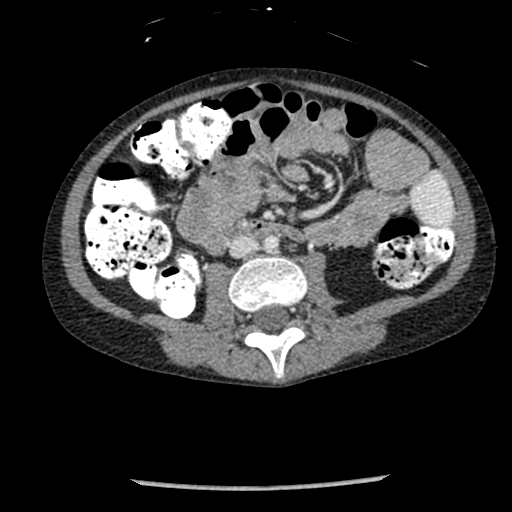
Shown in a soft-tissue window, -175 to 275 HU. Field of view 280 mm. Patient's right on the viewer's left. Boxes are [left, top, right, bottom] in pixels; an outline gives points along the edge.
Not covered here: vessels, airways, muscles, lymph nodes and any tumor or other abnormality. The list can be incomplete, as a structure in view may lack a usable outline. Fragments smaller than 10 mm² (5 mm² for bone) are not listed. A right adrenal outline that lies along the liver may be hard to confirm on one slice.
Axial CT, female aged 9.
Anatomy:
| Label | Position |
|---|---|
| Large intestine | outline 113,160 130,163 155,194 157,209 150,215 165,224 172,238 168,256 156,265 159,268 170,265 180,248 192,252 199,264 202,283 194,287 195,306 185,316 165,314 156,300 136,293 126,277 112,280 100,277 86,259 83,224 93,207 95,179 99,169; outline 216,97 230,116 232,125 208,165 196,165 186,179 177,180 169,177 159,165 144,163 132,152 130,138 141,123 153,119 175,118 195,102; outline 396,216 413,218 418,223 434,229 450,228 453,231 453,246 449,257 420,282 406,289 394,289 384,284 375,275 372,266 380,230 386,221 |
| Small intestine | outline 258,82 299,92 307,100 327,108 358,103 374,110 382,124 424,152 445,177 453,198 451,225 434,227 425,223 408,206 386,219 363,245 318,245 310,242 303,232 305,226 340,212 352,202 358,191 373,188 364,166 366,140 347,138 346,156 334,151 307,150 292,158 276,155 262,166 290,195 295,196 294,202 266,201 263,196 253,213 245,214 205,245 184,238 178,231 176,219 186,194 200,172 213,162 234,126 221,96 239,86; [281, 164, 309, 181] |
| Duodenum | outline 253,219 290,226 299,231 303,235 304,239 303,241 297,241 279,232 273,232 262,237 241,235 234,238 222,254 214,255 208,251 208,245 221,234 237,224 |
| Bones | outline 286,260 300,269 306,282 305,292 299,299 288,304 273,302 254,310 243,309 232,301 229,295 230,284 242,266 268,263 273,266 275,263; outline 291,327 299,328 304,333 304,336 288,349 284,359 283,373 281,376 278,377 267,355 260,348 256,346 249,346 245,342 245,339 248,334 255,331 266,335 278,336 |
| Skin surface | outline 245,67 303,68 351,78 410,106 452,143 481,188 495,236 491,287 482,308 466,327 412,353 284,387 216,383 139,368 89,347 63,327 50,305 44,286 42,245 54,198 80,153 108,124 149,97 204,74 |